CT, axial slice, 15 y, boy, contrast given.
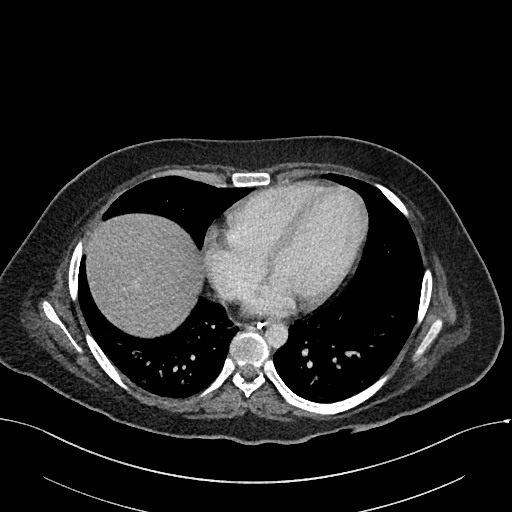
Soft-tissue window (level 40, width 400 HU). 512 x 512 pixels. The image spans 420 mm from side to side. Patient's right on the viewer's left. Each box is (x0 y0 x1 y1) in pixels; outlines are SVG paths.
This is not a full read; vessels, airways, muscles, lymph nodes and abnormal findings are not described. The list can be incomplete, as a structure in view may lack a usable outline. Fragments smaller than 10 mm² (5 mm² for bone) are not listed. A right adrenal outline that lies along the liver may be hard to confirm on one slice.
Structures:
- Right lung: outline M82 264L89 293L99 312L112 326L134 338L153 340L171 334L186 321L201 298L221 306L229 322L224 328L231 335L227 338L223 364L215 377L190 395H178L154 390L148 387L149 382L144 377L135 380L126 374L98 344L86 322L78 298V276Z with a hole M133 349L142 352L141 359L132 355Z with a hole M191 353L196 356L193 361L189 358Z with a hole M176 363L179 369L174 374L171 368Z; outline M166 176H179L216 188H246L248 191L211 221L200 245L177 221L165 215L131 211L107 218L104 216L125 192L143 182Z
- Liver: outline M130 214H152L179 226L194 243L202 263L201 286L191 310L174 329L154 337L134 335L112 323L98 307L86 271L88 242L95 230L112 218Z
- Heart: outline M308 179H323L344 186L358 194L365 205L367 232L353 274L330 303L307 317H300L289 324L267 316L245 319L226 304L208 278L204 259L206 234L221 214L247 195L263 188Z
- Vertebral canal: (242 365 256 378)
- Esophagus: (251 318 269 334)
- Left lung: outline M332 174L373 186L403 215L415 237L423 275L415 322L388 367L372 383L347 397L318 401L295 393L284 382L274 365V355L288 341L290 327L295 322L307 320L320 312L345 289L362 258L370 223L366 203L354 189L331 179L329 176Z with a hole M304 347L309 350L305 358L301 355Z with a hole M346 349H355L361 356L348 358L343 353Z with a hole M334 356L342 366L339 370L331 361Z with a hole M308 359L314 363L311 368L305 365Z
- Bone: outline M45 302L53 309L58 319L79 348V350L72 343L64 330L46 315L44 310Z; outline M80 243L81 256L77 271V289L75 297L73 298L70 293L68 275L73 253L78 244Z; outline M87 336H89L99 347L114 368L120 381L125 386L124 387L116 382L100 365L88 345L86 339Z; outline M228 359L233 364V369L217 387L204 393L216 381L222 372L226 360Z; (232 173 268 186); outline M237 373L243 379V384H253L255 382L254 380L260 373L263 376L264 380L248 396H246L244 391L237 386L233 381V377Z; (238 360 244 365); outline M248 333L257 334L260 336L267 346V356L258 366H256L253 362H257L262 357L263 346L258 340L251 336L240 337L241 335Z; outline M269 361L272 363L277 375L283 383L294 394L305 400L317 404H332L341 402L359 394L380 380L384 378L385 379L370 396L356 405L335 413L323 414L312 412L290 403L282 395L268 376V371L264 368V366L265 363Z; outline M377 185L382 186L390 191L403 204L406 213L400 210Z; outline M437 321H439L441 325L435 336L424 350L423 358L418 360L414 359L415 354L419 351V348L422 345L432 325Z; outline M427 271L431 276V293L425 313L420 320L418 312L420 307L422 283Z
- Body surface (skin): outline M293 136H344L377 144L416 164L441 189L489 273L503 314V340L499 352L478 381L430 407L372 429L340 431L300 443L244 445L227 439H180L143 431L87 409L40 381L0 364L1 270L52 199L77 174L107 154L153 140H261Z